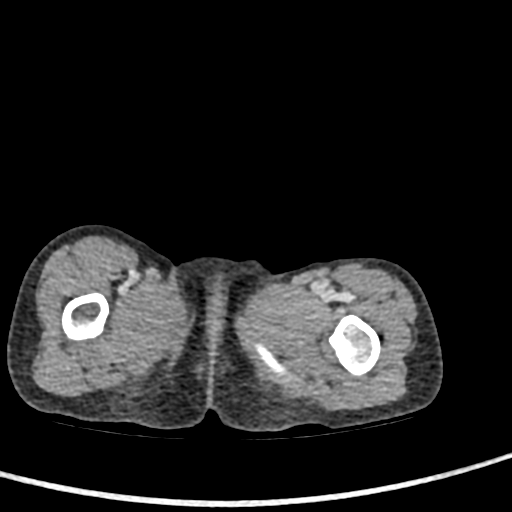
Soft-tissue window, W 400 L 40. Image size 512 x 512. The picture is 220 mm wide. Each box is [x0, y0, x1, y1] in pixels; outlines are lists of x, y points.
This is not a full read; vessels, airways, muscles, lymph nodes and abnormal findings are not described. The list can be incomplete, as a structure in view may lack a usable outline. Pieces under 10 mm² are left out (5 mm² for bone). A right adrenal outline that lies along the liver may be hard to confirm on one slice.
Pediatric CT, axial slice, 3 y, female, with contrast.
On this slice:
- Right proximal femur: [62, 293, 108, 339]
- Left proximal femur: [329, 315, 379, 374]
- Other bones: [257, 345, 283, 372]
- Outer skin contour: outline 87,225 120,230 170,258 182,260 225,257 250,260 275,269 356,257 391,262 416,281 431,310 442,357 437,392 425,407 409,417 349,431 302,427 277,432 246,432 214,420 184,429 159,430 87,422 41,411 22,398 8,372 4,349 10,321 24,275 37,254 58,235